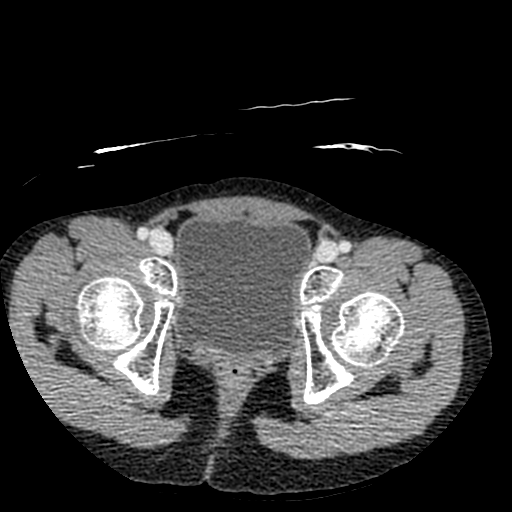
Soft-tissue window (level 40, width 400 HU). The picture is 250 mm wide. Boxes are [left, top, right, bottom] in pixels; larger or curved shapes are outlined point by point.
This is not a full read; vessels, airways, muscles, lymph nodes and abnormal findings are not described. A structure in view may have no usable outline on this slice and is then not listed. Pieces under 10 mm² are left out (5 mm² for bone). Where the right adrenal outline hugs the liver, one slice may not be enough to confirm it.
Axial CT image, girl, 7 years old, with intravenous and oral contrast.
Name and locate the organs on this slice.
[{"structure": "right proximal femur", "location": ["outline 107,278 118,278 128,282 141,302 136,318 139,327 136,337 127,345 114,350 99,349 88,341 82,332 78,312 80,298 86,287"]},
{"structure": "urinary bladder", "location": ["outline 194,220 291,223 305,233 309,250 294,290 296,330 285,346 262,355 243,357 198,343 183,345 180,342 178,234 183,225"]},
{"structure": "rectum", "location": ["[212, 359, 253, 397]"]},
{"structure": "left proximal femur", "location": ["outline 364,293 379,294 391,300 403,320 403,330 397,344 378,365 350,363 332,344 332,334 341,324 339,317 341,307"]},
{"structure": "other bones", "location": ["outline 159,300 173,304 172,316 169,318 167,333 160,351 157,378 159,388 154,394 146,394 140,391 123,372 117,369 114,366 114,362 118,356 128,352 150,332 155,318 154,305", "[139, 258, 176, 295]", "[300, 266, 343, 303]", "outline 315,305 320,306 318,310 320,315 319,332 323,344 332,357 353,378 347,385 332,392 322,401 316,404 309,404 304,400 303,391 307,381 307,355 301,320 302,312 309,311"]},
{"structure": "skin surface", "location": ["outline 231,177 257,177 290,184 350,214 411,236 449,258 474,285 489,325 491,344 487,362 470,394 447,425 401,465 353,485 284,495 146,483 125,475 86,447 54,413 35,385 20,355 1,300 1,252 26,230 51,218 128,204 182,186"]}]